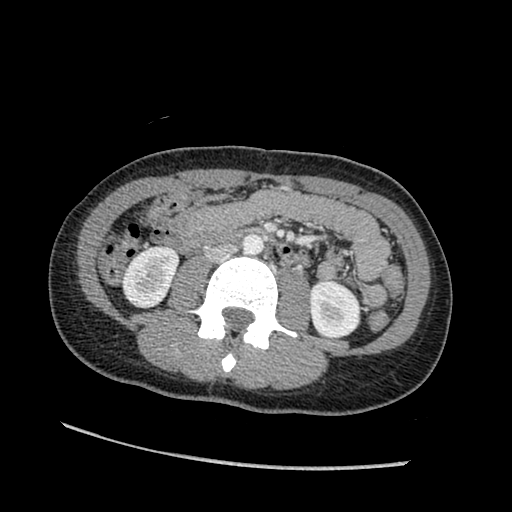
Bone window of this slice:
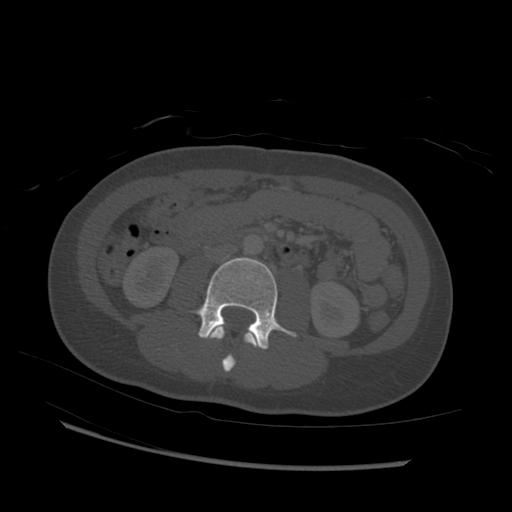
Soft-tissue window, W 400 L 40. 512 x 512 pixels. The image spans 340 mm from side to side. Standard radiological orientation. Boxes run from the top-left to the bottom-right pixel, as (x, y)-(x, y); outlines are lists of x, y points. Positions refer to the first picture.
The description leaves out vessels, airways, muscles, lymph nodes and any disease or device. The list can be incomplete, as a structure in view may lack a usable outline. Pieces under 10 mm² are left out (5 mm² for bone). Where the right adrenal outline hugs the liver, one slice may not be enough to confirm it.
Transverse CT slice, 16 y, girl, IV contrast given.
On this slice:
The small intestine is at outline (265, 187) (327, 196) (371, 213) (379, 223) (379, 234) (391, 247) (387, 264) (373, 281) (361, 279) (348, 236) (285, 215) (254, 223) (233, 239) (202, 247) (188, 255) (180, 255) (167, 243) (150, 241) (150, 230) (154, 226) (191, 208) (238, 202); (275, 242)-(312, 266); (315, 248)-(345, 280); (361, 283)-(386, 309); about 47.4 cm² on this slice. The large intestine is at outline (186, 190) (203, 190) (205, 192) (185, 208) (170, 214) (164, 220) (154, 225) (142, 227) (139, 246) (126, 265) (119, 286) (112, 287) (106, 284) (96, 268) (96, 257) (104, 238) (112, 232) (122, 234) (125, 223) (136, 221) (149, 208) (156, 197); (366, 309)-(389, 333); (381, 262)-(403, 299); about 18.0 cm² on this slice. The right kidney is at outline (155, 246) (165, 246) (175, 251) (178, 256) (178, 262) (171, 276) (168, 290) (162, 299) (150, 307) (141, 308) (132, 304) (126, 298) (123, 291) (123, 280) (132, 260) (141, 252); about 11.1 cm² on this slice. Left kidney: (310, 281)-(359, 337); about 10.1 cm² on this slice. The skeleton is at outline (230, 259) (252, 259) (270, 270) (277, 288) (275, 319) (282, 327) (294, 332) (295, 337) (274, 329) (268, 336) (268, 346) (265, 349) (254, 347) (244, 341) (244, 334) (255, 316) (250, 310) (239, 306) (226, 306) (221, 310) (225, 322) (222, 338) (201, 338) (198, 335) (201, 318) (194, 311) (204, 303) (214, 272); (221, 354)-(235, 371). Outer skin contour at outline (188, 146) (251, 146) (342, 156) (387, 174) (412, 196) (437, 237) (451, 281) (451, 315) (446, 340) (436, 365) (415, 390) (390, 404) (351, 415) (257, 413) (223, 403) (167, 397) (115, 381) (91, 369) (68, 348) (54, 323) (48, 293) (50, 255) (61, 225) (71, 210) (117, 169) (155, 152).